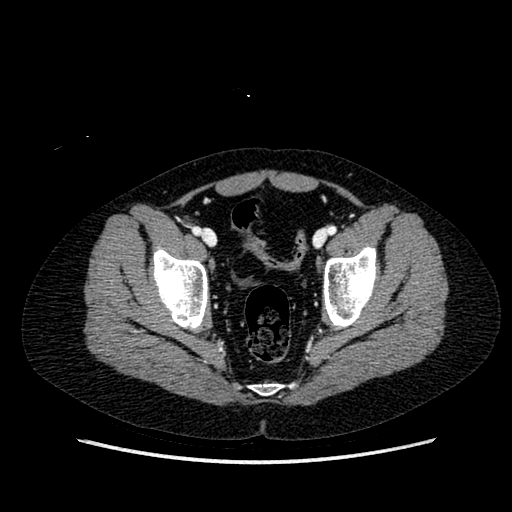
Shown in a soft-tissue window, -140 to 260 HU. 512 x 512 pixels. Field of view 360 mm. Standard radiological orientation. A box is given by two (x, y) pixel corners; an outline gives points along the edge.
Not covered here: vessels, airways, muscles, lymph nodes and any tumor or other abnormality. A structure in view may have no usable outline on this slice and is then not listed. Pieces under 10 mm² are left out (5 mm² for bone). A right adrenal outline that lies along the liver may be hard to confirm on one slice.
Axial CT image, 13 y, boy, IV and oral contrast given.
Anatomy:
Large intestine at outline (254, 194) (260, 194) (265, 198) (261, 209) (258, 230) (266, 239) (269, 252) (273, 257) (279, 259) (290, 258) (294, 252) (296, 231) (299, 228) (303, 228) (305, 231) (306, 252) (301, 265) (296, 270) (282, 271) (267, 267) (248, 248) (243, 238) (232, 228) (229, 219) (232, 207) (237, 201); (233, 276)-(258, 286). Rectum: outline (263, 284) (275, 284) (281, 287) (289, 299) (289, 346) (286, 353) (273, 363) (260, 361) (249, 350) (246, 342) (244, 302) (249, 291). The bones are at outline (159, 249) (176, 259) (197, 261) (205, 270) (207, 280) (206, 307) (200, 324) (194, 328) (190, 324) (184, 327) (175, 322) (171, 310) (162, 301) (158, 291) (159, 287) (154, 278) (153, 258) (154, 253); (248, 384)-(283, 395); outline (366, 247) (375, 250) (375, 278) (371, 294) (354, 321) (346, 326) (335, 325) (325, 308) (324, 274) (326, 263) (332, 258) (353, 257). Skin surface: outline (243, 147) (312, 149) (341, 156) (402, 187) (455, 225) (487, 267) (499, 297) (499, 330) (490, 353) (481, 365) (453, 388) (396, 419) (349, 435) (292, 443) (260, 436) (235, 442) (207, 441) (141, 429) (100, 413) (45, 381) (33, 369) (24, 351) (22, 313) (30, 286) (56, 244) (91, 212) (135, 186) (195, 158).